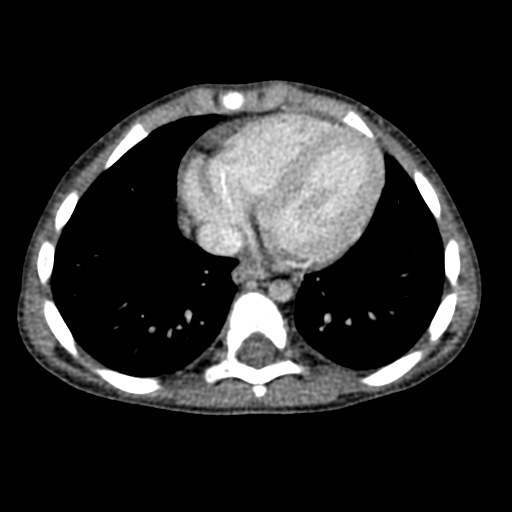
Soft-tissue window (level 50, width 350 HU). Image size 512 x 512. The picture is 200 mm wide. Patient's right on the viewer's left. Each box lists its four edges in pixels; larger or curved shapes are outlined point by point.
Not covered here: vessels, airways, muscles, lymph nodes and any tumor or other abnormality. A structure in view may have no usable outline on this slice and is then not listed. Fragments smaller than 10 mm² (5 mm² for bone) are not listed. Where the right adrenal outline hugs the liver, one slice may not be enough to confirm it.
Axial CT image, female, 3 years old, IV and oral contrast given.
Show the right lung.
Outline (213, 114) (218, 119) (190, 143) (179, 159) (175, 172) (173, 216) (184, 239) (212, 256) (236, 262) (229, 272) (235, 291) (219, 331) (195, 357) (180, 367) (153, 375) (126, 373) (110, 367) (84, 348) (65, 321) (52, 290) (56, 248) (80, 200) (96, 180) (128, 151) (162, 126) (183, 118) with a hole (187, 307) (194, 313) (189, 331) (175, 332) (169, 340) (165, 336) (166, 329) (183, 322) (183, 310).
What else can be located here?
Vertebral canal: outline (251, 338) (262, 338) (270, 343) (274, 351) (271, 360) (264, 364) (251, 365) (243, 359) (241, 355) (242, 347)
Left lung: outline (388, 158) (393, 159) (412, 181) (437, 228) (443, 251) (441, 293) (428, 324) (408, 349) (375, 367) (352, 367) (330, 358) (303, 336) (296, 326) (296, 299) (306, 276) (335, 264) (366, 231) (386, 185) with a hole (330, 309) (333, 311) (332, 321) (320, 332) (317, 328) (321, 318)
Heart: outline (282, 112) (311, 114) (348, 125) (377, 146) (383, 161) (379, 197) (360, 235) (335, 260) (304, 272) (272, 269) (220, 247) (200, 227) (187, 199) (188, 170) (208, 141) (249, 118)
Esophagus: left=238, top=267, right=268, bottom=286
Bone: left=37, top=243, right=53, bottom=280; outline (47, 303) (50, 303) (55, 307) (69, 330) (72, 345) (75, 350) (74, 353) (66, 348) (51, 330) (44, 312) (45, 305); left=55, top=194, right=77, bottom=228; outline (103, 371) (112, 371) (140, 379) (149, 379) (155, 384) (156, 388) (153, 391) (146, 393) (129, 392) (115, 386) (107, 380) (101, 374) (101, 372); outline (137, 124) (139, 124) (142, 127) (143, 130) (146, 132) (146, 135) (128, 148) (114, 162) (110, 165) (107, 165) (107, 161) (114, 150); outline (249, 293) (257, 293) (274, 305) (285, 331) (285, 343) (279, 347) (263, 332) (252, 331) (241, 341) (233, 352) (232, 358) (239, 364) (257, 370) (287, 361) (300, 368) (297, 372) (284, 373) (265, 381) (266, 389) (260, 395) (254, 393) (250, 382) (240, 377) (227, 376) (208, 381) (206, 376) (209, 369) (230, 359) (227, 342) (231, 328) (230, 319) (235, 304) (243, 295); left=224, top=93, right=242, bottom=108; left=344, top=112, right=371, bottom=135; outline (414, 353) (417, 353) (419, 355) (419, 358) (407, 371) (394, 380) (381, 385) (372, 385) (365, 381) (367, 378) (397, 360); left=415, top=174, right=440, bottom=215; left=430, top=295, right=456, bottom=339; left=445, top=242, right=459, bottom=283
Body surface (skin): outline (256, 80) (303, 82) (354, 98) (394, 124) (429, 161) (467, 229) (479, 266) (479, 309) (461, 350) (442, 369) (402, 391) (339, 409) (291, 415) (198, 415) (156, 409) (87, 393) (47, 371) (30, 354) (20, 334) (18, 294) (30, 239) (66, 171) (113, 126) (171, 92) (198, 84)